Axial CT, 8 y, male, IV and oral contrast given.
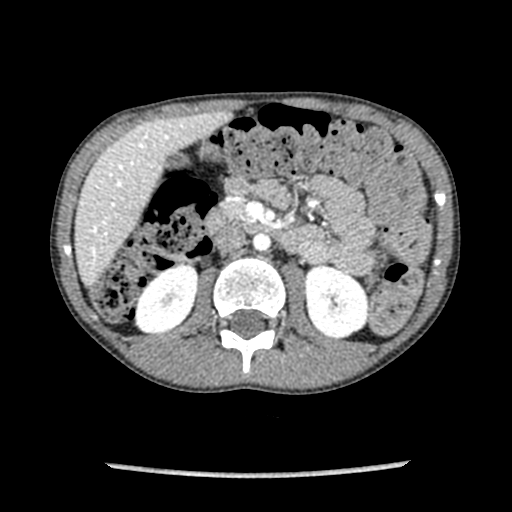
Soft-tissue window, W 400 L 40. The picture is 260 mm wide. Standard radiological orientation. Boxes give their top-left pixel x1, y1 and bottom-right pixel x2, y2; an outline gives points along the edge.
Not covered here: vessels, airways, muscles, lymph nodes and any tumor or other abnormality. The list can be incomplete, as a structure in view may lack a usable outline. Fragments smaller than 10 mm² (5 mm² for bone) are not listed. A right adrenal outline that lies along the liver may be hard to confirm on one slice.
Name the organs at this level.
Spinal canal, liver, gallbladder, pancreas, duodenum, small intestine, large intestine, right kidney and left kidney.
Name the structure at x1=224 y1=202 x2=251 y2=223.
Pancreas.
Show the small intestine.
Outline [307, 175, 343, 180, 354, 185, 364, 196, 369, 218, 369, 277, 330, 265, 311, 264, 296, 253, 305, 233, 292, 226, 310, 224, 322, 228, 328, 223, 324, 208, 311, 187, 295, 200, 288, 213, 275, 210, 255, 197, 234, 194, 229, 190, 231, 182, 237, 178, 257, 180].
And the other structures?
Spinal canal: x1=231 y1=310 x2=264 y2=336
Liver: outline [222, 110, 228, 110, 229, 115, 169, 155, 132, 225, 94, 276, 82, 283, 74, 254, 75, 215, 82, 186, 92, 165, 124, 134, 138, 126]
Gallbladder: x1=169 y1=153 x2=189 y2=168
Duodenum: x1=210 y1=209 x2=227 y2=231; outline [254, 224, 266, 224, 283, 229, 299, 231, 303, 234, 301, 243, 296, 249, 291, 251, 286, 248, 274, 236, 265, 231, 251, 233, 249, 229]
Large intestine: outline [173, 174, 196, 174, 214, 186, 222, 203, 209, 213, 208, 223, 211, 239, 221, 254, 220, 262, 211, 268, 182, 264, 164, 269, 142, 288, 131, 318, 124, 323, 111, 323, 97, 312, 86, 288, 118, 254, 160, 178]; outline [278, 101, 376, 124, 393, 134, 419, 161, 428, 194, 424, 211, 432, 222, 433, 236, 430, 252, 423, 263, 425, 274, 415, 305, 406, 324, 389, 337, 376, 335, 369, 320, 369, 298, 377, 273, 373, 206, 361, 185, 323, 172, 232, 176, 223, 167, 199, 160, 204, 136, 233, 117, 251, 114, 270, 102]
Right kidney: outline [175, 268, 189, 268, 195, 271, 195, 295, 186, 314, 176, 325, 164, 331, 149, 333, 143, 330, 135, 320, 140, 298, 156, 277]
Left kidney: outline [316, 268, 326, 268, 339, 272, 353, 280, 362, 289, 366, 301, 366, 315, 364, 322, 353, 331, 335, 336, 320, 329, 312, 320, 306, 281, 309, 273]
Skeleton: x1=64 y1=247 x2=70 y2=253; x1=92 y1=315 x2=97 y2=321; outline [246, 258, 253, 258, 257, 260, 257, 263, 269, 264, 279, 276, 283, 286, 284, 301, 274, 316, 249, 307, 241, 307, 221, 316, 215, 305, 214, 290, 221, 272, 232, 262]; outline [224, 330, 231, 331, 245, 340, 249, 340, 263, 331, 273, 332, 274, 338, 272, 345, 269, 348, 259, 348, 253, 351, 249, 359, 249, 370, 244, 372, 242, 353, 237, 348, 227, 348, 222, 345, 221, 333]; x1=434 y1=259 x2=441 y2=266; x1=435 y1=193 x2=445 y2=205
Outer skin contour: outline [225, 92, 327, 92, 375, 102, 407, 116, 425, 130, 441, 150, 451, 170, 458, 200, 460, 239, 457, 272, 447, 301, 430, 327, 407, 350, 379, 370, 349, 385, 309, 394, 247, 389, 201, 393, 166, 387, 134, 372, 99, 345, 76, 321, 60, 293, 50, 257, 50, 226, 60, 178, 81, 141, 103, 120, 127, 108, 181, 96]